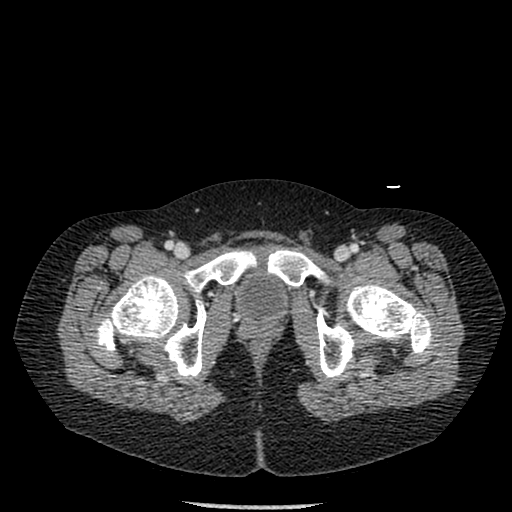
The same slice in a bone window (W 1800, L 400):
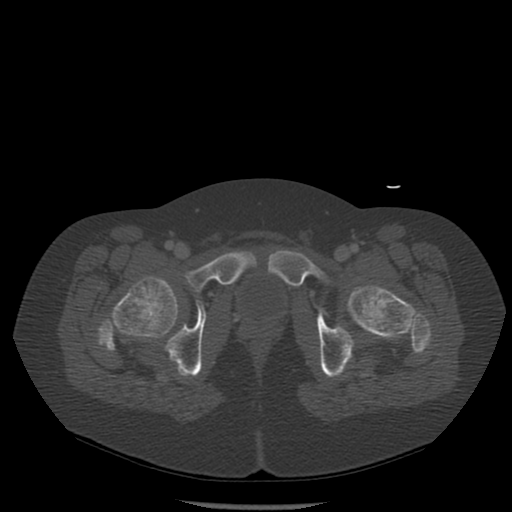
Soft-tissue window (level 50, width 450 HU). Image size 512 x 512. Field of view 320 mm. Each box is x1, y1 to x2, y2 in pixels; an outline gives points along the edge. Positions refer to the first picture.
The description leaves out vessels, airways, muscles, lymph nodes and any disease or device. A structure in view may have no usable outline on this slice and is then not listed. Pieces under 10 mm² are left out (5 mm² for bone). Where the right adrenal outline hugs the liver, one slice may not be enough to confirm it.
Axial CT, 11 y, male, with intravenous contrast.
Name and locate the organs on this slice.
[{"structure": "right proximal femur", "location": ["outline [147, 277, 160, 278, 172, 289, 177, 301, 177, 312, 173, 325, 166, 332, 154, 336, 135, 336, 117, 332, 113, 336, 113, 350, 107, 350, 99, 337, 102, 324, 109, 318, 113, 308, 129, 288]"]},
{"structure": "urinary bladder", "location": ["x1=237 y1=271 x2=287 y2=327"]},
{"structure": "rectum", "location": ["x1=249 y1=340 x2=267 y2=363"]},
{"structure": "prostate", "location": ["x1=254 y1=329 x2=264 y2=337"]},
{"structure": "left proximal femur", "location": ["outline [367, 285, 389, 291, 426, 319, 430, 335, 425, 347, 420, 352, 413, 349, 409, 332, 399, 336, 381, 335, 365, 329, 353, 319, 348, 309, 350, 296, 355, 289]"]},
{"structure": "other bones", "location": ["outline [197, 300, 203, 306, 206, 314, 201, 338, 202, 366, 197, 375, 193, 376, 188, 374, 183, 376, 179, 374, 177, 364, 170, 359, 169, 353, 164, 347, 167, 341, 177, 333, 184, 324, 189, 328, 192, 328, 195, 325, 198, 310, 196, 304]", "outline [230, 252, 250, 252, 255, 258, 255, 264, 246, 266, 232, 283, 222, 284, 216, 279, 209, 279, 199, 291, 196, 291, 188, 282, 185, 276, 186, 274, 196, 270, 217, 257]", "outline [278, 250, 287, 250, 302, 254, 333, 280, 330, 283, 326, 283, 321, 278, 310, 273, 299, 285, 294, 286, 287, 283, 277, 274, 268, 270, 268, 258, 270, 254]", "x1=316 y1=310 x2=353 y2=377"]},
{"structure": "skin surface", "location": ["outline [256, 178, 305, 184, 362, 208, 406, 208, 435, 214, 458, 227, 483, 256, 501, 295, 501, 326, 474, 388, 451, 420, 428, 442, 374, 463, 334, 473, 301, 477, 267, 473, 216, 477, 162, 467, 88, 439, 68, 428, 41, 394, 18, 349, 15, 327, 30, 278, 56, 238, 76, 222, 91, 216, 155, 208, 213, 184]"]}]